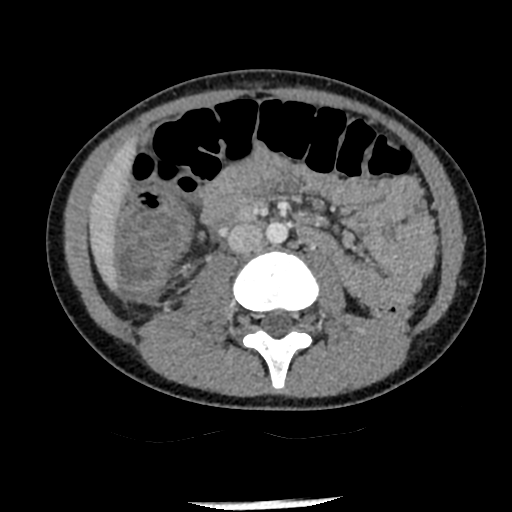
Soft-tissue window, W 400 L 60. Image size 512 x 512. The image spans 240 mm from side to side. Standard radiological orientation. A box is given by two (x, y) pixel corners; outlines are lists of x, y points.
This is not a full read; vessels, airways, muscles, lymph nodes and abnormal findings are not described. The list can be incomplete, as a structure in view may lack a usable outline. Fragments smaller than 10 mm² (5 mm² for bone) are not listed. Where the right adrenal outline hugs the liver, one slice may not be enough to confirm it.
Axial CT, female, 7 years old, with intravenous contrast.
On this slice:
Liver at outline (131, 137) (135, 139) (136, 143) (129, 164) (127, 184) (113, 229) (112, 255) (116, 288) (112, 291) (102, 278) (92, 254) (89, 238) (90, 205) (96, 185) (105, 169). Gallbladder at (141, 128)-(151, 145). Duodenum: (210, 212)-(236, 231). Small intestine: outline (256, 144) (274, 156) (296, 161) (313, 174) (354, 179) (411, 175) (419, 181) (435, 224) (438, 244) (433, 269) (410, 306) (402, 301) (385, 299) (372, 307) (361, 307) (344, 285) (333, 262) (321, 250) (307, 247) (299, 240) (299, 223) (324, 231) (355, 260) (383, 279) (388, 277) (363, 243) (345, 226) (338, 209) (314, 195) (265, 193) (253, 202) (252, 211) (256, 217) (253, 221) (241, 222) (232, 210) (228, 210) (209, 223) (199, 223) (204, 190) (226, 167) (252, 156). The large intestine is at outline (241, 96) (280, 96) (357, 114) (403, 142) (414, 156) (413, 167) (406, 175) (391, 177) (345, 177) (319, 173) (296, 159) (272, 153) (257, 142) (250, 155) (228, 164) (204, 187) (191, 244) (162, 289) (149, 298) (127, 295) (118, 282) (114, 248) (118, 217) (136, 151) (148, 145) (159, 120) (174, 118) (190, 108); (370, 301)-(411, 322). Skeleton: outline (270, 252) (293, 255) (310, 271) (317, 284) (318, 293) (309, 305) (297, 310) (276, 307) (257, 311) (244, 307) (235, 298) (234, 284) (243, 268) (254, 258); outline (260, 330) (275, 340) (280, 340) (293, 331) (305, 333) (311, 338) (309, 345) (303, 348) (298, 348) (293, 353) (285, 373) (282, 387) (276, 388) (273, 386) (270, 369) (263, 356) (255, 348) (247, 347) (243, 343) (243, 338) (246, 335). Outer skin contour: outline (242, 69) (306, 72) (338, 80) (372, 94) (405, 114) (434, 138) (456, 162) (475, 196) (485, 236) (485, 268) (475, 305) (456, 338) (432, 364) (377, 397) (344, 407) (304, 411) (232, 409) (187, 401) (148, 387) (115, 368) (83, 338) (58, 299) (48, 268) (46, 227) (54, 191) (74, 156) (102, 128) (146, 98) (193, 78).